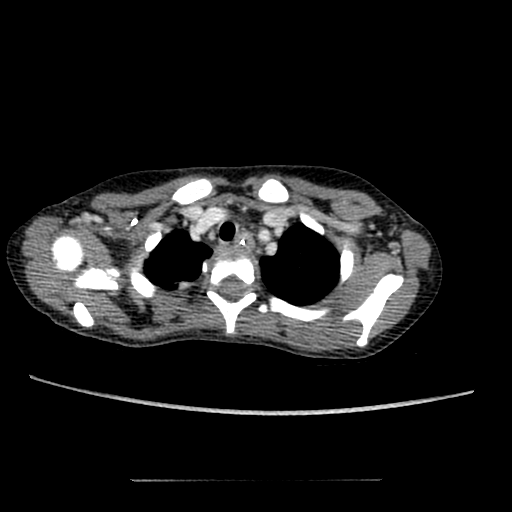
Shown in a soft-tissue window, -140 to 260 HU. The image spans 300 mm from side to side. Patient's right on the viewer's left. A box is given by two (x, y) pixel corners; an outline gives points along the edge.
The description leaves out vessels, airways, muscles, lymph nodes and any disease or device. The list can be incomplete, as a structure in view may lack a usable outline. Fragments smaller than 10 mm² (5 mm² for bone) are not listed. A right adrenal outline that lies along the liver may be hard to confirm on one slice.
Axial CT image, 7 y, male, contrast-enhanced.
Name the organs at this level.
Spinal canal, right lung, left lung and esophagus.
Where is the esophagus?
Outline (242, 230) (247, 230) (252, 234) (254, 244) (252, 249) (244, 249) (234, 244) (235, 236); 1.1 cm².
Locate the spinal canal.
Outline (227, 276) (234, 276) (240, 279) (245, 285) (245, 292) (240, 298) (225, 298) (218, 292) (217, 288) (220, 280).
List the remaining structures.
- Right lung: outline (176, 230) (185, 232) (193, 242) (200, 242) (206, 245) (211, 253) (201, 262) (199, 274) (195, 278) (190, 281) (184, 279) (175, 281) (173, 287) (168, 289) (154, 283) (146, 274) (144, 266) (161, 241); 8.6 cm²
- Left lung: outline (299, 223) (326, 240) (339, 257) (339, 269) (334, 285) (319, 299) (304, 304) (292, 303) (274, 294) (262, 279) (260, 265) (264, 257) (273, 256) (277, 252) (278, 244) (285, 232); 15.5 cm²
- Bones: outline (63, 236) (69, 236) (76, 240) (79, 243) (82, 252) (80, 262) (71, 270) (65, 270) (57, 267) (57, 260) (54, 259) (54, 254) (52, 250) (53, 245) (57, 239); outline (77, 302) (82, 303) (88, 311) (93, 320) (93, 323) (91, 325) (82, 325) (74, 315) (73, 308); outline (91, 268) (100, 269) (104, 271) (112, 268) (116, 270) (119, 274) (114, 279) (114, 281) (117, 284) (117, 288) (95, 289) (87, 287) (78, 287) (75, 284) (76, 278) (82, 275) (84, 271); outline (133, 269) (136, 269) (136, 271) (153, 286) (153, 291) (150, 296) (147, 297) (142, 295) (133, 286) (131, 282) (131, 274); (145, 233)-(161, 252); outline (201, 179) (207, 180) (211, 185) (211, 190) (207, 195) (191, 203) (186, 204) (182, 204) (173, 199) (173, 195) (179, 188) (187, 183); outline (209, 291) (214, 292) (229, 303) (238, 302) (247, 293) (255, 294) (255, 299) (242, 308) (237, 314) (232, 332) (227, 331) (226, 321) (223, 314) (209, 298) (207, 294); outline (242, 257) (248, 259) (253, 267) (254, 279) (251, 283) (247, 284) (234, 273) (231, 273) (223, 277) (217, 284) (211, 282) (210, 279) (212, 270) (220, 260) (234, 262); outline (269, 179) (278, 181) (285, 188) (288, 194) (288, 197) (285, 201) (270, 202) (262, 199) (258, 195) (258, 192) (263, 184); outline (273, 298) (282, 300) (292, 306) (299, 308) (308, 310) (325, 310) (325, 312) (317, 318) (306, 321) (290, 317) (284, 315) (279, 311) (272, 310) (271, 300); (300, 213)-(323, 233); outline (344, 247) (352, 253) (353, 265) (352, 271) (349, 276) (346, 279) (342, 280) (340, 259) (342, 252) (345, 248); outline (388, 274) (401, 276) (403, 281) (401, 285) (394, 292) (392, 292) (385, 301) (381, 312) (370, 328) (366, 342) (363, 345) (358, 345) (357, 341) (362, 334) (363, 325) (358, 319) (345, 320) (344, 317) (350, 312) (357, 309) (373, 292) (378, 282)
- Skin surface: outline (261, 164) (326, 166) (355, 174) (380, 190) (429, 232) (441, 260) (439, 288) (426, 310) (389, 346) (369, 357) (341, 360) (306, 357) (262, 345) (216, 341) (125, 347) (65, 331) (28, 302) (10, 273) (7, 245) (24, 222) (43, 208) (104, 180) (141, 170)